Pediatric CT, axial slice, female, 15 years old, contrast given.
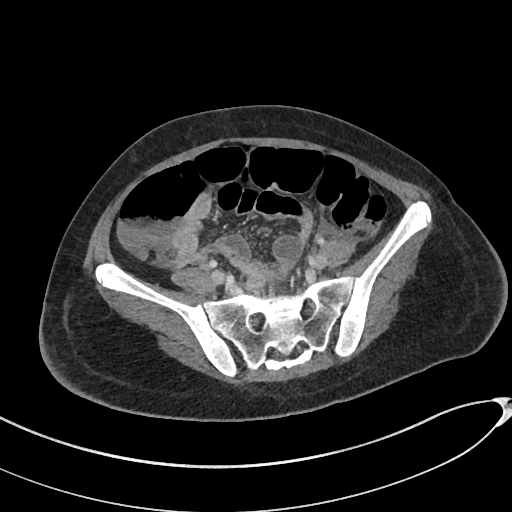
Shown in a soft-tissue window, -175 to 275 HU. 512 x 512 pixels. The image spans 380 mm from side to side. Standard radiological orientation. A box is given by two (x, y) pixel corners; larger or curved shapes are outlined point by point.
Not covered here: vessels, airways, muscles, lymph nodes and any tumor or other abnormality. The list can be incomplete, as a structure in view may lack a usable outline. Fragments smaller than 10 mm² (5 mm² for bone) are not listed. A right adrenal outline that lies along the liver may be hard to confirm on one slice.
On this slice:
[{"structure": "small intestine", "location": ["outline (226, 145) (240, 145) (245, 151) (246, 162) (238, 177) (242, 184) (295, 197) (313, 217) (311, 234) (297, 265) (283, 281) (268, 287) (249, 289) (240, 272) (216, 251) (202, 263) (180, 269) (158, 270) (149, 265) (157, 253) (168, 253) (173, 249) (172, 235) (176, 223) (189, 213) (209, 185) (200, 175) (193, 157) (208, 148)"], "area": "about 69.1 cm² on this slice"},
{"structure": "large intestine", "location": ["outline (186, 158) (193, 160) (198, 174) (207, 182) (207, 186) (187, 213) (175, 221) (171, 232) (171, 249) (151, 250) (145, 260) (130, 255) (116, 234) (118, 210) (124, 197) (137, 182) (149, 174)", "outline (254, 145) (313, 148) (349, 160) (369, 178) (371, 190) (381, 193) (388, 201) (387, 213) (380, 227) (370, 234) (361, 230) (348, 233) (337, 227) (310, 190) (295, 195) (243, 183) (240, 175) (248, 162) (248, 150)"], "area": "about 71.2 cm² on this slice"},
{"structure": "skeleton", "location": ["outline (107, 263) (113, 264) (135, 280) (167, 298) (192, 307) (200, 305) (210, 327) (227, 346) (235, 365) (235, 373) (233, 375) (222, 373) (208, 359) (187, 322) (175, 310) (155, 301) (106, 287) (98, 281) (95, 275) (96, 269) (98, 266)", "outline (417, 202) (427, 205) (430, 219) (393, 253) (377, 273) (368, 299) (363, 330) (354, 350) (348, 355) (337, 353) (336, 345) (352, 287) (329, 330) (325, 347) (314, 349) (309, 359) (290, 367) (284, 365) (269, 369) (264, 363) (256, 368) (249, 367) (235, 344) (212, 325) (204, 306) (208, 302) (226, 300) (240, 293) (260, 299) (291, 298) (300, 296) (312, 284) (321, 281) (342, 277) (354, 281) (378, 256) (410, 206) with a hole (305, 297) (310, 297) (316, 304) (312, 315) (306, 319) (299, 315) with a hole (257, 311) (266, 316) (259, 332) (247, 320) (251, 313) with a hole (301, 339) (310, 348) (296, 359) (282, 362) (265, 359) (264, 352) (269, 346) (285, 351)"]},
{"structure": "outer skin contour", "location": ["outline (257, 105) (304, 108) (338, 118) (398, 148) (435, 175) (491, 244) (507, 276) (509, 298) (492, 334) (478, 350) (464, 357) (438, 363) (348, 401) (274, 419) (185, 421) (147, 417) (105, 407) (70, 391) (53, 376) (44, 362) (39, 329) (56, 253) (82, 202) (112, 163) (134, 142) (158, 126) (200, 112)"]}]